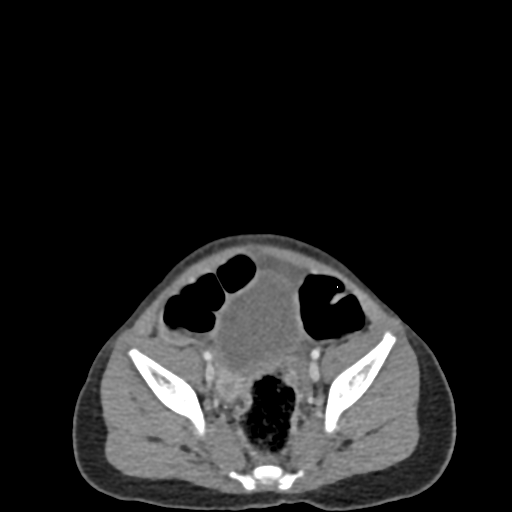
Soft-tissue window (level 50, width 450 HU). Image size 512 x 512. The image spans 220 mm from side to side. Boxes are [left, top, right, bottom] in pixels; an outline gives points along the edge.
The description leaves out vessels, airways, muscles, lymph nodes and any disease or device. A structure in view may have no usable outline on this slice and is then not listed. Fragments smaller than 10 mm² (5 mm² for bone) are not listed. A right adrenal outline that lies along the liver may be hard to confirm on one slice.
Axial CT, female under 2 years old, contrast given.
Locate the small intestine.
Outline 240,251 249,252 257,259 258,271 246,286 228,297 219,312 210,341 205,344 176,345 162,339 155,330 155,321 165,297 178,286.
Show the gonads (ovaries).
At [217, 371, 240, 401]; [288, 356, 303, 374].
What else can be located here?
Large intestine: outline 278,361 282,361 285,364 293,379 279,391 265,397 255,399 248,399 243,397 242,393 246,382 264,368; outline 263,254 342,279 354,291 363,306 367,316 365,327 354,335 329,343 309,343 302,330 292,289 274,272 260,268 259,258
Urinary bladder: outline 263,271 275,275 290,290 300,328 300,342 294,351 253,374 235,375 218,364 213,348 214,335 229,299 247,288
Rectum: outline 290,384 293,384 297,390 299,406 289,450 279,461 254,462 247,455 238,438 235,415 244,399 267,398
Bones: outline 132,349 137,350 181,378 193,390 204,421 204,430 201,434 187,416 175,412 154,393 129,354; [230, 472, 254, 489]; outline 260,466 275,466 279,468 281,470 281,477 285,475 296,475 299,472 301,472 302,474 297,476 288,488 282,489 279,487 280,482 277,478 273,479 267,477 264,479 264,482 261,479 254,476 255,469; outline 387,332 395,340 371,383 351,405 340,413 336,421 336,426 330,432 327,431 325,428 325,414 332,383 342,372 371,351
Skin surface: outline 240,234 279,234 326,252 391,308 429,347 443,371 453,399 455,441 445,468 426,489 409,497 352,511 326,511 303,502 239,511 205,511 119,499 103,493 86,480 74,455 72,422 78,396 96,356 179,261 209,242